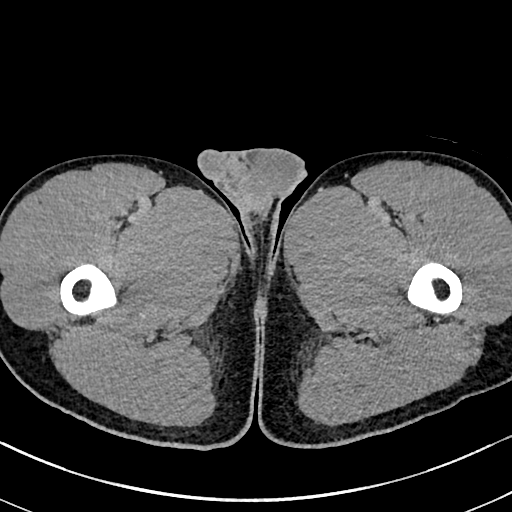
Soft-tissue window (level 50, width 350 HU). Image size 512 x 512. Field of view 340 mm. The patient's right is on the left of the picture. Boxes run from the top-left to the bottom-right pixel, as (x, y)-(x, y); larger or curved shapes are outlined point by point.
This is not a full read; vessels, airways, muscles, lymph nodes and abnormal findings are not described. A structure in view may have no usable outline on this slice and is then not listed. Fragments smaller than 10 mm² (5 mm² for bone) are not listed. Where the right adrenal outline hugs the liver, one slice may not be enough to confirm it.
Pediatric CT, axial slice, 15 y, male, with contrast.
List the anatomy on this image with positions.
[{"structure": "gonads (testes)", "location": ["outline (250, 150) (279, 150) (290, 153) (296, 157) (301, 165) (301, 170) (292, 186) (287, 191) (271, 193) (245, 159) (245, 153)", "outline (248, 182) (255, 182) (260, 184) (267, 195) (266, 198) (262, 201) (253, 200) (246, 189) (246, 184)"]},
{"structure": "bones", "location": ["outline (85, 264) (95, 266) (106, 276) (114, 289) (115, 303) (94, 312) (74, 314) (64, 307) (59, 292) (60, 286) (62, 280) (72, 270)", "outline (429, 263) (441, 264) (453, 272) (460, 281) (462, 298) (459, 305) (453, 311) (444, 313) (435, 312) (415, 305) (408, 298) (408, 289) (412, 278) (422, 266)"]},
{"structure": "skin surface", "location": ["outline (253, 148) (291, 152) (302, 161) (310, 176) (316, 176) (347, 158) (386, 150) (449, 154) (471, 162) (488, 174) (511, 199) (511, 382) (401, 429) (340, 447) (289, 447) (252, 428) (230, 445) (201, 451) (157, 447) (96, 429) (38, 399) (1, 363) (0, 212) (25, 182) (50, 166) (84, 156) (137, 154) (192, 167) (208, 150)"]}]